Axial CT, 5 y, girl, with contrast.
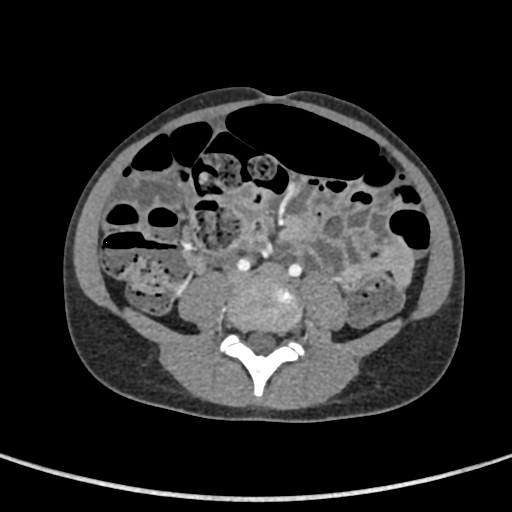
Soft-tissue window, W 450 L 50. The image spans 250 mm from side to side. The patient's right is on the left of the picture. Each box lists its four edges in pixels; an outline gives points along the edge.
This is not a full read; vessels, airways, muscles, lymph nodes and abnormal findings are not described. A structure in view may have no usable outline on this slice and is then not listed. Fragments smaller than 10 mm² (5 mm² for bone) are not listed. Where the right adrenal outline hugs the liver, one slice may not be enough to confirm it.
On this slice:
The small bowel is at outline (162, 131) (167, 134) (169, 150) (174, 162) (190, 175) (189, 181) (194, 199) (184, 210) (186, 216) (182, 218) (173, 208) (160, 202) (143, 211) (133, 200) (125, 198) (116, 198) (106, 205) (116, 178) (133, 154) (145, 142); outline (236, 248) (244, 248) (251, 250) (254, 253) (254, 256) (252, 258) (239, 258) (225, 265) (220, 266) (210, 266) (202, 260) (202, 254) (204, 253) (219, 256); outline (247, 186) (251, 186) (252, 188) (252, 192) (245, 203) (248, 208) (252, 210) (258, 210) (266, 204) (267, 199) (269, 197) (273, 199) (269, 206) (268, 213) (260, 214) (249, 221) (232, 203) (226, 199) (227, 196) (237, 194); outline (400, 172) (408, 176) (419, 192) (431, 227) (429, 250) (414, 262) (408, 285) (403, 287) (387, 270) (369, 271) (357, 283) (347, 285) (331, 275) (312, 274) (299, 265) (287, 265) (271, 259) (272, 246) (283, 228) (284, 211) (300, 178) (357, 183) (373, 190) (384, 190) with a hole (376, 244) (385, 248) (385, 256) (379, 263) (369, 264) (363, 258) (364, 252). Large bowel: outline (116, 201) (132, 202) (141, 212) (163, 205) (179, 217) (178, 243) (191, 268) (170, 308) (160, 315) (145, 313) (130, 304) (124, 294) (127, 283) (102, 268) (99, 255) (103, 237) (102, 218); outline (259, 102) (286, 102) (301, 106) (373, 138) (393, 164) (395, 176) (388, 186) (375, 189) (358, 181) (296, 173) (281, 195) (268, 195) (258, 208) (247, 204) (254, 191) (247, 184) (223, 198) (246, 222) (266, 216) (269, 225) (265, 239) (255, 249) (237, 246) (222, 253) (204, 251) (192, 232) (190, 209) (195, 193) (191, 174) (175, 161) (169, 133) (175, 126) (196, 119) (219, 126) (229, 111); outline (373, 272) (381, 272) (387, 275) (401, 288) (405, 294) (404, 304) (398, 312) (389, 317) (379, 319) (363, 327) (354, 327) (346, 319) (346, 298) (368, 274); left=365, top=246, right=384, bottom=263. The bone is at outline (231, 335) (234, 335) (240, 343) (249, 348) (256, 356) (267, 357) (275, 350) (284, 346) (286, 347) (291, 342) (298, 344) (302, 348) (303, 353) (299, 354) (294, 360) (283, 361) (265, 381) (261, 395) (257, 396) (254, 393) (253, 378) (246, 366) (237, 357) (231, 356) (224, 350) (220, 349) (222, 342); left=278, top=290, right=291, bottom=301. The body surface (skin) is at outline (235, 87) (248, 88) (273, 99) (314, 92) (350, 102) (371, 114) (402, 140) (442, 190) (455, 219) (462, 247) (463, 314) (458, 342) (449, 365) (437, 382) (415, 400) (374, 415) (310, 423) (212, 419) (125, 397) (96, 379) (80, 359) (66, 320) (63, 258) (70, 220) (86, 184) (112, 151) (163, 111) (202, 92).